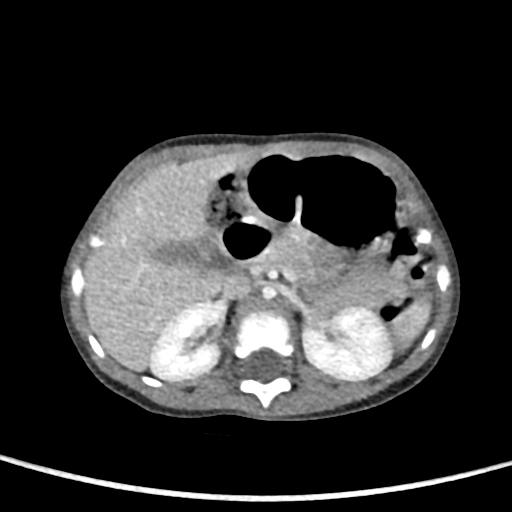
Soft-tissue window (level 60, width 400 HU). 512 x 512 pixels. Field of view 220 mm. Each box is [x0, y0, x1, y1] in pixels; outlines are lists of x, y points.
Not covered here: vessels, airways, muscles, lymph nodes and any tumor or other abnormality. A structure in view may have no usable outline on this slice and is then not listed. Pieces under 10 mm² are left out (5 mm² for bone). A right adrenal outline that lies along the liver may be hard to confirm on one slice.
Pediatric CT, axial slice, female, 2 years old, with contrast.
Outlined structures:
[{"structure": "liver", "location": ["outline 240,152 257,155 246,165 221,175 208,188 204,197 204,218 208,225 201,233 194,237 161,241 148,248 144,255 151,262 174,268 243,275 251,280 250,283 225,285 216,295 195,301 172,316 149,346 145,371 123,366 96,336 84,301 88,261 101,242 111,216 131,186 152,170"], "area": "area 33.0 cm²"},
{"structure": "gallbladder", "location": ["outline 174,239 187,239 196,242 201,249 203,263 198,267 181,267 154,261 147,257 146,254 149,250 169,240"], "area": "area 2.3 cm²"},
{"structure": "right kidney", "location": ["outline 205,300 222,301 226,305 225,313 219,321 193,331 181,346 181,352 191,354 206,344 215,343 220,350 218,360 208,370 191,379 161,379 152,372 150,367 152,345 164,327 177,314"], "area": "area 6.9 cm²"},
{"structure": "large bowel", "location": ["outline 246,168 244,190 249,212 238,219 229,221 219,230 221,244 231,258 234,269 229,273 208,269 205,266 206,258 200,243 201,236 210,226 206,216 207,195 221,178", "outline 402,224 413,225 415,239 427,244 433,251 435,277 429,296 416,299 387,323 373,308 370,265 373,256 389,242 397,227"], "area": "area 13.4 cm²"},
{"structure": "duodenum", "location": ["outline 234,221 241,221 268,228 272,232 271,241 263,251 252,257 244,260 232,257 222,241 221,232 228,224"], "area": "area 2.8 cm²"},
{"structure": "vertebral canal", "location": ["outline 262,349 274,352 278,356 281,366 278,375 268,381 257,380 250,376 246,371 245,364 248,357 254,352"]},
{"structure": "stomach", "location": ["outline 274,151 291,155 351,154 383,167 395,178 401,196 397,224 386,242 371,254 364,273 336,277 304,243 283,233 254,210 246,189 248,172 260,156"], "area": "area 25.3 cm²"},
{"structure": "pancreas", "location": ["outline 278,237 290,238 303,245 325,268 328,273 327,278 320,283 304,284 295,271 288,265 282,269 272,268 265,270 262,265 264,256 274,239", "outline 358,277 365,278 369,282 371,288 371,296 367,305 346,306 333,311 324,311 316,306 315,302 324,294 341,283"], "area": "area 5.8 cm²"},
{"structure": "left kidney", "location": ["outline 350,307 362,307 374,312 385,328 390,345 390,359 386,367 364,380 346,380 325,373 312,365 304,352 302,333 305,328 327,332 333,326 334,315"], "area": "area 8.9 cm²"},
{"structure": "spleen", "location": ["outline 420,300 426,300 429,303 429,316 425,325 416,338 405,350 400,353 397,351 394,342 394,320 403,311"], "area": "area 2.3 cm²"},
{"structure": "bone", "location": ["[72, 270, 83, 294]", "[89, 336, 103, 356]", "[143, 377, 160, 386]", "outline 262,313 274,317 280,317 285,321 288,333 286,342 292,348 288,355 283,355 266,346 254,349 244,357 240,357 236,354 236,347 240,342 238,336 243,321 252,314 259,315", "outline 278,378 286,379 289,382 289,388 286,391 281,391 276,394 265,406 254,393 243,391 240,387 242,382 245,380 253,380 262,384 268,384", "[417, 230, 430, 242]", "[422, 330, 434, 347]", "[437, 266, 449, 290]"]},
{"structure": "body surface (skin)", "location": ["outline 202,133 336,133 357,136 384,146 411,169 445,226 460,278 460,301 453,330 441,356 425,377 400,395 359,412 321,419 268,421 232,416 185,419 160,415 117,394 94,375 74,345 62,312 60,278 68,248 103,187 125,160 157,142"]}]